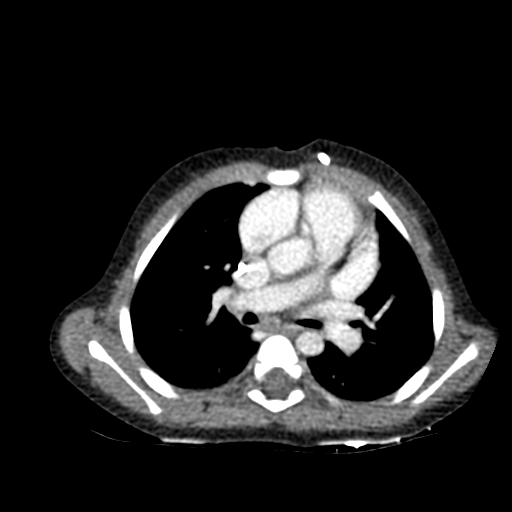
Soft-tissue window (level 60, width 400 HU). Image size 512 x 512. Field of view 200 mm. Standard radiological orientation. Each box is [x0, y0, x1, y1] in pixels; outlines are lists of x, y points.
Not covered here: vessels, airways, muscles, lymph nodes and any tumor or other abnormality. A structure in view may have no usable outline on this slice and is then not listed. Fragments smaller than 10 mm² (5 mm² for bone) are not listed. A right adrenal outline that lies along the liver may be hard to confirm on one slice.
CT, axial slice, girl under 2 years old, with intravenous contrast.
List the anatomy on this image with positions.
| Structure | Location |
|---|---|
| Vertebral canal | [265, 372, 288, 396] |
| Right lung | outline 233,183 259,184 262,189 244,206 239,216 237,229 241,257 229,281 213,294 212,306 215,310 223,308 237,317 249,312 254,314 256,321 250,327 257,349 236,375 218,385 180,387 160,376 140,355 132,331 132,297 148,263 184,213 208,191 |
| Left lung | outline 380,216 407,244 423,276 431,300 432,342 426,359 399,386 382,395 363,398 320,381 310,361 321,355 329,344 340,352 341,361 348,364 362,347 375,343 365,333 378,329 378,322 395,296 390,294 373,312 368,305 358,301 375,282 383,266 378,226 |
| Heart | outline 303,184 325,186 352,198 368,215 377,237 378,260 373,277 356,296 333,307 303,309 271,296 250,271 240,244 239,221 251,200 270,190 |
| Esophagus | [261, 317, 296, 336] |
| Bone | outline 92,340 96,341 118,367 156,404 160,409 158,413 155,414 150,411 146,401 141,395 114,368 104,361 92,356 88,346 88,344; [121, 313, 132, 347]; outline 170,222 171,224 169,228 148,258 143,268 143,271 138,276 136,276 135,272 144,252 157,236 160,228; [140, 368, 176, 397]; [248, 390, 303, 411]; [255, 335, 301, 379]; [268, 170, 298, 183]; outline 376,194 380,196 400,224 405,228 408,238 399,229 390,223 390,221 382,213 382,211 371,200 371,198; [394, 367, 429, 402]; outline 471,344 475,345 477,354 448,376 424,400 418,403 414,403 414,400 422,392 438,380; [434, 296, 442, 335] |
| Body surface (skin) | outline 318,138 335,140 373,154 393,166 414,186 433,212 473,302 498,329 497,340 483,372 460,408 434,425 424,436 382,449 375,449 359,439 310,451 267,447 174,447 159,443 106,412 63,377 49,351 51,325 62,308 101,276 135,206 165,170 181,159 208,148 275,146 292,149 |